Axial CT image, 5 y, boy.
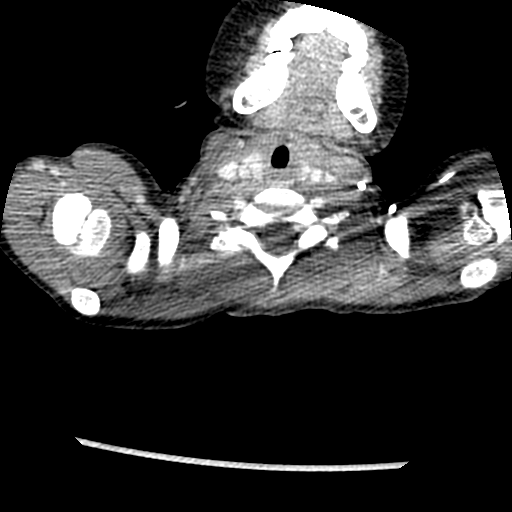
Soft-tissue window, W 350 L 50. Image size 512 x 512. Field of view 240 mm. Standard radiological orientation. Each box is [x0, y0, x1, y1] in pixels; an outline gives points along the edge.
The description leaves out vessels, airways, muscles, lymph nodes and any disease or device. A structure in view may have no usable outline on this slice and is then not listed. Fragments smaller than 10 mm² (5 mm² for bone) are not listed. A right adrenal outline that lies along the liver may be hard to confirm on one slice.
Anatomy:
| Structure | Location |
|---|---|
| Spinal canal | outline 276,221 290,223 295,228 296,232 296,239 294,243 290,247 280,252 269,251 263,245 260,238 261,232 264,227 |
| Esophagus | outline 272,169 291,170 295,175 295,182 287,186 269,186 266,183 265,175 268,171 |
| Bones | outline 75,193 79,193 89,200 91,213 97,209 104,210 109,218 109,232 97,254 75,253 68,244 60,243 54,236 52,225 54,207 65,194; outline 75,288 83,288 95,293 99,300 99,307 95,313 83,313 74,306 71,297 72,290; outline 142,232 149,239 149,250 147,253 147,258 141,269 137,271 131,271 128,267 128,262 136,244 137,235; outline 166,218 171,218 175,222 178,231 178,242 175,251 171,257 171,260 167,264 161,264 158,259 159,227; [211, 211, 225, 219]; outline 235,227 240,227 243,230 251,233 256,239 260,248 271,256 279,258 294,252 291,262 283,271 275,284 272,272 249,247 239,243 238,246 240,248 238,250 231,251 213,248 211,246 214,238 216,238 220,232 225,232 227,228; outline 303,5 349,17 365,33 367,58 357,73 363,80 376,115 376,123 369,132 358,131 338,106 335,87 343,72 342,63 352,55 348,42 331,33 326,26 320,31 299,32 289,38 289,51 294,56 287,64 283,88 272,103 249,114 234,109 235,90 265,65 264,60 271,53 267,48 272,28 289,9; outline 236,200 239,200 246,205 251,204 266,214 278,213 274,215 270,221 267,221 261,225 249,226 240,219 240,214 243,211 243,209 241,207 236,207; outline 270,187 279,187 292,190 303,198 304,204 309,204 312,200 320,198 322,200 321,203 319,205 314,205 311,208 316,220 310,224 322,226 326,232 325,236 312,245 304,248 300,247 298,241 308,226 285,218 292,216 303,206 297,203 294,205 283,205 274,203 271,204 264,201 256,202 254,198 260,192; [323, 212, 347, 223]; [327, 238, 337, 247]; outline 400,216 404,216 406,220 408,234 407,257 402,257 389,244 385,234 387,222 392,218 397,218; outline 485,259 489,259 495,263 496,267 494,274 489,280 478,286 465,286 461,281 461,275 464,268 475,261; outline 480,190 502,191 509,233 508,236 499,243 497,240 497,232 492,226 489,227 491,230 491,235 488,238 479,237 476,240 480,242 478,244 468,243 468,241 464,238 465,225 474,217 474,215 486,225 488,226 490,224 484,218 482,210 483,206 478,197 478,192 |
| Skin surface | outline 240,0 309,1 368,26 400,47 409,71 407,100 394,135 374,162 375,177 386,192 401,196 449,156 469,148 484,151 493,163 510,206 509,281 470,301 400,314 310,310 276,316 218,316 182,328 131,330 101,327 76,319 1,254 1,208 17,168 31,156 62,154 86,144 104,143 133,155 161,182 173,183 187,172 212,122 212,106 205,85 210,46 232,2 |